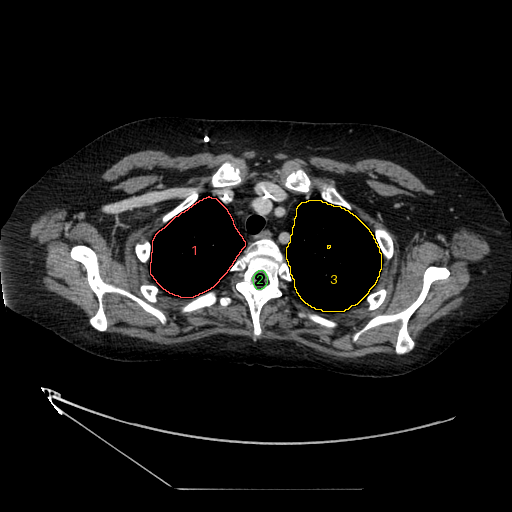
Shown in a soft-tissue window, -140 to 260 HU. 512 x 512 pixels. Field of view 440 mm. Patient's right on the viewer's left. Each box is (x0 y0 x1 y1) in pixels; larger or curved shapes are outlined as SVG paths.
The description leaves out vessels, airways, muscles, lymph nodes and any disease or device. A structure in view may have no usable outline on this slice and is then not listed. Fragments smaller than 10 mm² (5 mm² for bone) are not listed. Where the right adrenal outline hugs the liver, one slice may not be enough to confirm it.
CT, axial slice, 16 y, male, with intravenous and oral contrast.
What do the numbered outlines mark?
1: right lung
2: spinal canal
3: left lung
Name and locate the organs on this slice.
- Spinal canal: (252 270 267 289)
- Right lung: outline M208 196L216 198L227 209L245 246L213 287L193 297H180L163 289L150 274L152 240L175 216Z
- Left lung: outline M308 200L340 206L355 215L369 229L381 253V269L375 284L357 304L344 311L315 309L300 298L294 287L286 247L296 208Z
- Esophagus: (253 233 268 239)
- Bones: outline M80 245L88 247L97 256L99 275L104 283L122 289L159 310L165 317L164 322L162 323L154 315L147 312L130 297L117 292H104L102 294L101 303L106 317L107 326L104 330H99L94 327L90 320L96 314L100 302L97 295L87 283V271L85 267L81 262L73 260L69 254L72 248Z; (135 242 150 262); (141 285 157 302); outline M193 193L197 195V198L189 206L181 210L166 221L162 219L165 215L171 212Z; outline M209 293L215 297V301L211 305L204 306L191 311H186L184 309L189 303Z; (212 162 241 187); (220 298 229 306); outline M262 239H269L277 246L282 257L281 260L288 269L290 279H285L279 274L277 275V287L281 295L270 298L262 306L259 314L261 332L256 335L247 300L235 287L238 282L244 280L243 275L248 265H245L241 273L233 270L232 267L246 255L251 243Z with a hole M259 269L266 272L270 281L269 285L262 290H257L250 282L252 275Z; (285 169 310 192); outline M311 316H318L328 320L332 322L333 325L330 327L322 325L313 320Z; outline M328 187H332L350 207L348 208L343 205L326 200L322 196V192L325 190V188Z; outline M392 314L393 315L391 321L381 323L363 331L358 336V338L354 340V336L361 331L376 316Z; (367 289 386 309); (375 230 393 258); outline M431 266L444 267L450 274L445 280H436L431 283L425 299L409 317L407 321V331L408 335L413 342V346L410 349L402 353H399L396 351L397 336L402 325L405 322V316L401 312L409 307L417 299L423 285V274Z
- Skin surface: outline M160 116L354 122L384 126L421 140L479 181L509 222L511 271L507 300L492 317L429 363L391 377H359L305 367H266L211 360L116 361L89 353L10 309L1 293L0 239L1 228L20 197L50 168L99 136L130 122Z